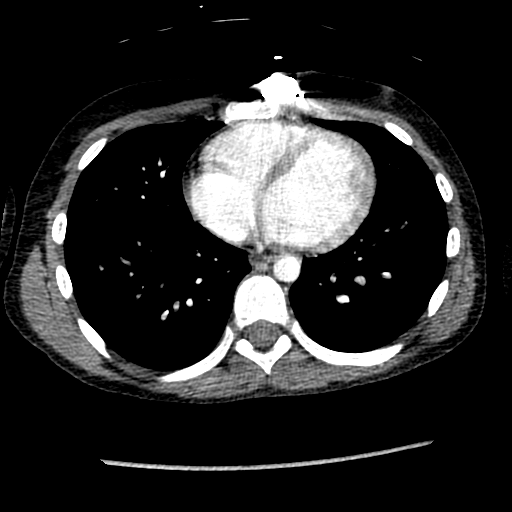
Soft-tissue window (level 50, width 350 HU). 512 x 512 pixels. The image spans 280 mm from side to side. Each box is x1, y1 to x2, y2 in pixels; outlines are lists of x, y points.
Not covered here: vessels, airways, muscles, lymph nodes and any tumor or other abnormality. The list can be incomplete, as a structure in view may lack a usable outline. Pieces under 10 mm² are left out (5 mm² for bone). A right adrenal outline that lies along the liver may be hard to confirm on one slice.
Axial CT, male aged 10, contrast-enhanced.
Outlined structures:
| Organ or tissue | Where |
|---|---|
| Right lung | outline [196, 120, 221, 125, 207, 135, 185, 161, 181, 172, 183, 200, 194, 222, 246, 254, 249, 270, 233, 290, 229, 314, 209, 352, 182, 367, 156, 369, 136, 363, 116, 351, 82, 313, 64, 251, 68, 208, 82, 172, 110, 142, 137, 128] with a hole [187, 297, 195, 301, 191, 307, 184, 303] with a hole [176, 298, 180, 301, 178, 312, 171, 313, 162, 322, 160, 314] |
| Heart | outline [264, 119, 299, 121, 330, 129, 361, 145, 371, 159, 374, 190, 368, 211, 355, 231, 328, 251, 309, 253, 276, 246, 239, 245, 208, 229, 188, 208, 184, 177, 200, 144, 229, 125] |
| Spinal canal | x1=247 y1=321 x2=277 y2=349 |
| Esophagus | x1=249 y1=252 x2=270 y2=267 |
| Left lung | outline [323, 121, 372, 124, 408, 146, 431, 173, 447, 219, 443, 272, 424, 309, 396, 337, 363, 351, 331, 349, 314, 340, 300, 323, 290, 301, 290, 289, 302, 272, 304, 260, 317, 258, 345, 244, 368, 216, 377, 189, 377, 172, 369, 152, 351, 135, 324, 126, 320, 123] with a hole [384, 270, 392, 274, 389, 280, 379, 275] with a hole [356, 274, 367, 279, 362, 287, 352, 280] with a hole [338, 292, 346, 293, 350, 297, 349, 302, 338, 304, 334, 299] |
| Skeleton | x1=52 y1=213 x2=66 y2=242; x1=56 y1=266 x2=72 y2=297; x1=79 y1=140 x2=104 y2=168; outline [80, 320, 87, 323, 101, 338, 103, 342, 103, 347, 106, 352, 105, 354, 101, 353, 96, 349, 83, 334, 79, 325]; outline [228, 330, 232, 333, 232, 339, 229, 346, 224, 355, 211, 368, 189, 378, 177, 379, 172, 377, 177, 372, 186, 369, 209, 356, 224, 340]; x1=226 y1=102 x2=276 y2=118; x1=235 y1=276 x2=285 y2=325; outline [282, 335, 285, 335, 289, 339, 290, 346, 272, 364, 268, 373, 260, 365, 240, 353, 236, 349, 236, 344, 240, 340, 244, 339, 250, 343, 252, 349, 255, 352, 265, 354, 274, 349, 274, 345]; outline [294, 323, 297, 324, 302, 333, 310, 340, 324, 348, 335, 352, 355, 354, 377, 351, 390, 347, 398, 347, 398, 350, 386, 360, 373, 365, 341, 365, 329, 363, 312, 354, 300, 343, 292, 331]; x1=385 y1=123 x2=411 y2=144; outline [444, 281, 447, 282, 446, 294, 437, 309, 432, 314, 430, 314, 429, 302, 436, 289]; x1=436 y1=174 x2=452 y2=201; x1=447 y1=228 x2=459 y2=256 |
| Outer skin contour | outline [312, 71, 377, 82, 401, 92, 429, 114, 459, 157, 477, 198, 489, 261, 489, 282, 481, 315, 461, 343, 415, 369, 347, 389, 310, 395, 186, 404, 146, 400, 88, 385, 58, 367, 20, 334, 1, 297, 1, 216, 26, 191, 51, 143, 79, 110, 113, 90, 149, 80, 191, 78, 247, 89, 275, 73]; x1=501 y1=244 x2=510 y2=279 |